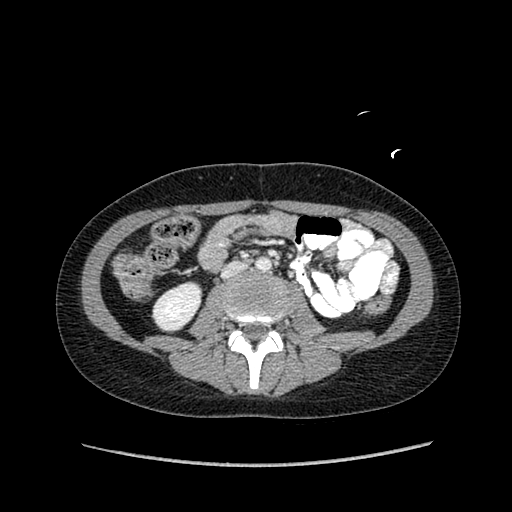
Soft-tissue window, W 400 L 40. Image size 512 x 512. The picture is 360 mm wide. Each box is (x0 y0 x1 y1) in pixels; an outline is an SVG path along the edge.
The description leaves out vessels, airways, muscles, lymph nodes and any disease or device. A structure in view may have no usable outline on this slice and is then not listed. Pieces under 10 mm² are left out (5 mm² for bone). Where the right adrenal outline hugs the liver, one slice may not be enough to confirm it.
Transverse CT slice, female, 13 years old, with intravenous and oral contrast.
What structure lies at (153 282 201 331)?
Right kidney.
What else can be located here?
Large bowel: outline M177 214L194 216L201 222V229L196 240L192 245L179 249L178 260L154 276V289L149 296L139 300L128 298L112 274L110 265L112 259L123 248L140 254L150 242L152 224Z; (364 296 392 316)
Small bowel: outline M269 208L289 214L347 218L368 228L376 238H386L399 265L394 291L385 294L378 289L370 298L359 301L352 310L339 317H326L312 306L300 284L287 273L289 263L297 255L293 242L285 236L255 232H248L228 245L227 258L217 273L202 268L197 253L214 222L230 214H263Z
Bone: outline M235 331L241 332L240 334L251 346V350L253 352L257 350L259 344L265 340L269 332L271 331H275L279 335L282 342L281 350L268 352L264 356L260 367L258 386L255 389L250 387L249 384V366L246 357L240 352L233 351L228 343L230 335Z; (239 315 255 322); (258 316 270 322)
Body surface (skin): outline M234 162H313L345 168L392 191L431 223L453 261L461 307L451 356L429 386L397 405L339 417H184L145 409L119 399L80 373L64 348L56 318L58 277L75 237L102 209L151 180L184 168Z